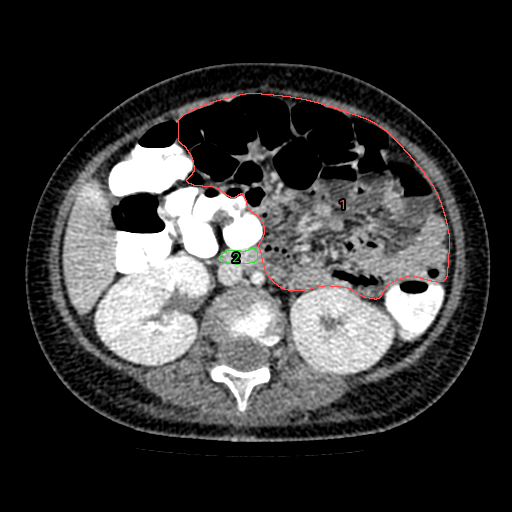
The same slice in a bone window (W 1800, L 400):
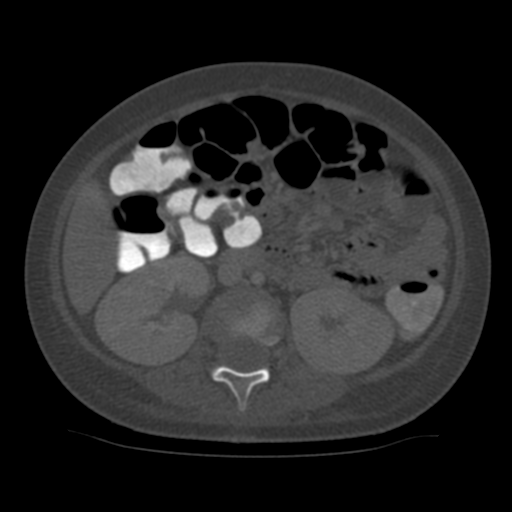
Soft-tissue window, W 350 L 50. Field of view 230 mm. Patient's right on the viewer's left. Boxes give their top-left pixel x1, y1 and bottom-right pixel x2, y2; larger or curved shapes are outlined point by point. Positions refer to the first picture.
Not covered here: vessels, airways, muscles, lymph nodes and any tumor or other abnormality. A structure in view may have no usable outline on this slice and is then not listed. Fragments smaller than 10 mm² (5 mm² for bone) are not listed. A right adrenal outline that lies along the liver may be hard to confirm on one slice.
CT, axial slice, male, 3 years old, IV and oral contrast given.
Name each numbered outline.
1: small intestine
2: duodenum
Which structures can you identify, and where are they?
Liver: outline [94, 182, 107, 205, 115, 233, 114, 274, 89, 310, 82, 315, 75, 309, 66, 289, 62, 252, 72, 206, 81, 190]; 10.4 cm²
Right kidney: outline [182, 255, 196, 258, 205, 266, 210, 287, 197, 297, 173, 296, 163, 309, 167, 313, 186, 313, 195, 319, 197, 335, 194, 342, 180, 357, 162, 365, 140, 365, 121, 358, 96, 334, 94, 317, 100, 300, 120, 279, 161, 260]; 17.6 cm²
Large intestine: outline [171, 118, 177, 121, 177, 143, 192, 163, 192, 170, 184, 182, 191, 186, 214, 188, 230, 199, 241, 195, 247, 210, 259, 220, 262, 235, 253, 245, 239, 249, 228, 247, 216, 230, 219, 250, 213, 257, 201, 258, 180, 249, 131, 273, 119, 273, 115, 265, 117, 233, 108, 187, 110, 170, 147, 127]; outline [405, 278, 417, 278, 437, 284, 442, 286, 445, 291, 441, 306, 430, 326, 421, 336, 409, 342, 399, 338, 396, 322, 384, 303, 386, 289]; 32.7 cm²
Small intestine: outline [245, 93, 282, 95, 318, 102, 366, 118, 386, 130, 420, 167, 437, 192, 449, 233, 446, 278, 436, 282, 406, 276, 390, 283, 376, 299, 340, 286, 288, 290, 274, 283, 264, 269, 258, 247, 264, 233, 261, 220, 248, 209, 241, 193, 230, 197, 215, 187, 188, 183, 186, 179, 194, 170, 193, 161, 178, 141, 178, 119, 183, 114, 204, 104]; 75.2 cm²
Duodenum: outline [250, 248, 254, 248, 257, 250, 257, 259, 254, 262, 235, 264, 223, 261, 219, 257, 226, 250, 244, 251]; 1.0 cm²
Spinal canal: outline [235, 342, 243, 342, 250, 344, 257, 350, 258, 361, 255, 365, 250, 367, 239, 367, 231, 362, 228, 355, 228, 351, 232, 344]
Left kidney: outline [325, 287, 350, 290, 378, 307, 390, 320, 393, 339, 371, 367, 350, 375, 323, 373, 308, 366, 296, 350, 291, 332, 292, 306, 301, 295]; 14.4 cm²
Bones: outline [221, 365, 225, 365, 240, 372, 249, 372, 262, 367, 266, 367, 269, 372, 269, 378, 267, 381, 258, 383, 251, 388, 247, 397, 248, 400, 243, 410, 239, 408, 238, 400, 229, 386, 225, 382, 216, 381, 212, 378, 212, 370, 217, 366]; outline [261, 303, 268, 304, 272, 309, 272, 316, 266, 323, 267, 325, 264, 328, 262, 334, 253, 337, 245, 332, 239, 332, 230, 329, 229, 323, 232, 320, 245, 319, 251, 313, 253, 306]; x1=259 y1=336 x2=278 y2=345
Skin surface: outline [242, 62, 320, 66, 349, 74, 383, 90, 414, 112, 440, 137, 462, 166, 476, 193, 487, 229, 490, 262, 487, 307, 479, 337, 467, 363, 448, 390, 423, 412, 397, 427, 360, 437, 283, 443, 230, 443, 144, 433, 104, 417, 78, 399, 56, 375, 38, 343, 26, 299, 26, 250, 36, 206, 60, 161, 100, 118, 137, 92, 197, 68]